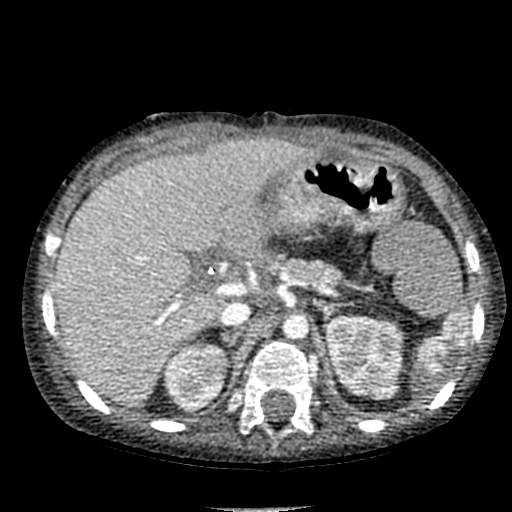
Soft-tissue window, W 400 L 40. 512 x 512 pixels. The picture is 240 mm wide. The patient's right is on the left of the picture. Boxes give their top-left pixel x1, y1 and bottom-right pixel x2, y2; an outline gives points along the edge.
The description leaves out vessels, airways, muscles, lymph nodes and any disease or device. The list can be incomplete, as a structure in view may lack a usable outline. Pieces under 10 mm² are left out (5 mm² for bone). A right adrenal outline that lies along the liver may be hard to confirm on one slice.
Axial CT image, male, 4 years old, IV contrast given.
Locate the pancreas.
Outline [291, 257, 305, 260, 317, 260, 323, 262, 337, 270, 342, 275, 342, 279, 340, 282, 331, 286, 308, 280, 296, 279, 289, 274, 281, 271, 278, 267, 281, 262]; area 2.6 cm².
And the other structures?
Vertebral canal: outline [276, 393, 280, 393, 287, 396, 292, 404, 291, 414, 287, 419, 280, 422, 270, 420, 264, 410, 265, 399, 268, 396]
Liver: outline [239, 139, 274, 140, 311, 153, 270, 179, 245, 215, 245, 233, 258, 244, 255, 258, 240, 257, 219, 243, 202, 250, 186, 250, 191, 274, 184, 286, 215, 296, 219, 302, 217, 317, 208, 326, 173, 346, 141, 406, 129, 408, 119, 405, 82, 375, 62, 335, 55, 274, 68, 226, 87, 198, 124, 170, 164, 154, 196, 152, 205, 146]; area 78.6 cm²
Spleen: outline [463, 301, 467, 303, 469, 310, 468, 328, 463, 349, 455, 368, 446, 381, 433, 393, 421, 399, 413, 399, 409, 391, 413, 350, 422, 340, 436, 336, 447, 315]; area 7.2 cm²
Stomach: outline [331, 155, 360, 156, 392, 168, 405, 189, 405, 206, 400, 215, 382, 229, 369, 232, 355, 230, 331, 219, 322, 219, 292, 231, 264, 232, 257, 229, 255, 217, 279, 183, 304, 162]; area 19.4 cm²
Large bowel: x1=348 y1=238 x2=365 y2=253; outline [410, 220, 425, 222, 441, 231, 459, 263, 461, 293, 456, 302, 437, 317, 420, 316, 401, 304, 394, 294, 393, 276, 369, 264, 378, 234, 390, 226]; area 14.6 cm²
Right adrenal: x1=220 y1=329 x2=240 y2=346
Left adrenal: x1=318 y1=298 x2=347 y2=321
Right kidney: outline [194, 343, 209, 343, 218, 346, 225, 354, 227, 369, 223, 384, 216, 397, 204, 407, 188, 412, 180, 407, 168, 392, 164, 382, 164, 371, 171, 357]; area 7.4 cm²
Left kidney: outline [338, 316, 387, 320, 400, 329, 402, 361, 394, 395, 381, 399, 361, 397, 349, 392, 338, 381, 326, 347, 326, 329, 330, 321]; area 11.8 cm²
Bone: x1=42 y1=295 x2=55 y2=333; x1=46 y1=236 x2=60 y2=254; x1=78 y1=382 x2=109 y2=413; x1=152 y1=420 x2=183 y2=431; outline [274, 342, 290, 344, 302, 353, 307, 365, 307, 383, 311, 388, 311, 395, 319, 402, 317, 405, 310, 404, 307, 408, 313, 430, 287, 433, 277, 444, 271, 443, 268, 434, 258, 423, 252, 426, 249, 433, 241, 431, 242, 413, 245, 408, 243, 403, 233, 411, 228, 408, 234, 394, 245, 395, 254, 360, 265, 346] with a hole [276, 387, 290, 392, 296, 401, 296, 410, 291, 421, 280, 432, 275, 432, 263, 421, 259, 401, 265, 391]; x1=360 y1=420 x2=383 y2=431; x1=429 y1=382 x2=454 y2=409; x1=466 y1=243 x2=479 y2=270; x1=472 y1=305 x2=483 y2=340
Body surface (skin): outline [170, 111, 364, 117, 404, 132, 443, 165, 484, 222, 507, 289, 506, 309, 487, 363, 470, 394, 452, 417, 426, 433, 366, 453, 313, 461, 249, 464, 185, 459, 137, 449, 79, 431, 55, 413, 34, 381, 22, 332, 23, 282, 34, 234, 60, 184, 91, 148, 130, 124]